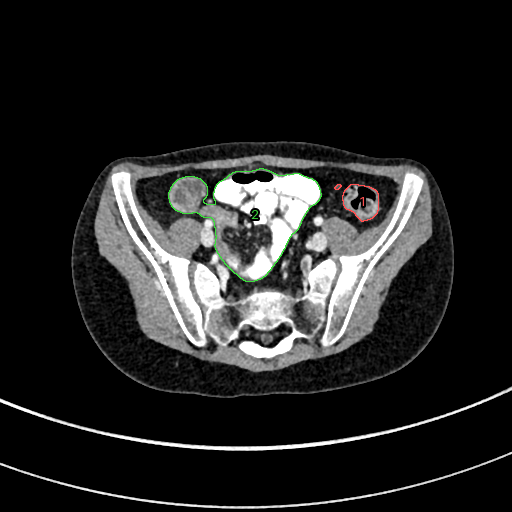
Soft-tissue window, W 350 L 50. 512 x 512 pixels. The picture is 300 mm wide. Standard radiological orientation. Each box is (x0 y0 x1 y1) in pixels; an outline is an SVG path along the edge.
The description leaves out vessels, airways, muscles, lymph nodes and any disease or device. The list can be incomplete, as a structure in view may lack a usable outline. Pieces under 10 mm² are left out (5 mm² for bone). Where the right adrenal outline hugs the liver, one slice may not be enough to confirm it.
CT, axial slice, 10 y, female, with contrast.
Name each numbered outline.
1: large intestine
2: small intestine
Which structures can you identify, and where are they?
The small intestine is at outline M259 168L278 175L299 173L312 178L317 182L321 196L308 209L267 274L254 281H245L217 253L213 220L196 212L175 210L169 202L168 192L177 179L194 176L207 186L203 201L214 204L213 192L219 181L235 171Z. The large intestine is at (334 184 341 189); (342 184 378 221). Bones at outline M119 172L129 175L135 207L156 243L169 254L188 261L189 289L202 315L204 342L200 345L192 342L185 334L154 267L124 223L112 184L113 175Z; outline M326 260L335 265V275L324 298V324L313 337L302 334L282 353L255 357L243 351L240 345L252 342L264 348H273L296 328L286 321L266 328L245 323L226 346L209 330V309L201 300L194 283L198 265L206 267L217 278L221 301L232 305L264 292L305 299L310 292L309 273Z; outline M408 174H414L421 179V188L409 217L370 270L343 332L333 342L325 344L322 340L328 324V306L342 271L340 258L356 256L367 251L381 237L394 215L404 179Z. The skin surface is at outline M277 140L311 142L384 159L406 158L429 171L443 198L453 238V281L437 330L423 350L397 371L336 391L309 395L250 394L220 399L167 393L137 383L113 365L95 343L82 318L74 292V231L96 179L109 164L130 156L147 157L222 142L267 143Z.